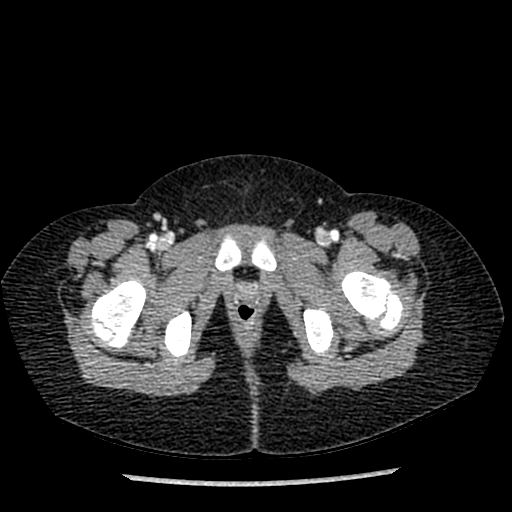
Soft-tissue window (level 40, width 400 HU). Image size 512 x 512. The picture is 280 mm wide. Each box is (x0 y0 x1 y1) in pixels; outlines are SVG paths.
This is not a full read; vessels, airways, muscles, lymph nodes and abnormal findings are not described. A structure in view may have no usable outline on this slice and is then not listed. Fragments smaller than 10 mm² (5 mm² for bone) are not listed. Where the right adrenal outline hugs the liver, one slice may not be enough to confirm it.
Transverse CT slice, male aged 5, IV and oral contrast given.
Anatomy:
Right proximal femur: outline M130 281L138 283L143 288V304L137 318L129 329L126 342L120 346H112L101 339L96 333L92 322V310L98 299L120 284Z; 7.1 cm². Prostate at outline M241 281H249L256 283L259 286L258 295L251 299L239 298L235 294L234 288L235 285Z; 1.2 cm². Rectum: outline M244 301H250L255 306L253 322L248 331L242 330L238 324L235 315L236 306Z; 1.5 cm². Left proximal femur at outline M352 272H363L387 282L389 290L398 297L401 304V314L394 328L390 330L380 328L379 322L383 318L382 314L376 317H369L355 308L342 286L345 277Z; 6.4 cm². Other bones at outline M184 312H186L191 319L190 343L187 349L188 350L184 354L175 356L166 346L165 332L170 321Z; outline M228 237L234 242L241 257L236 265L228 269L220 270L216 267L215 262L222 248V244Z; outline M260 242H262L265 245L273 258L275 267L272 269H266L253 263L252 261L253 251Z; outline M308 309L320 310L325 313L330 320V325L333 333L330 340V344L327 349L322 352L315 351L308 342L303 317L304 312Z; (375 315 382 322). The skin surface is at outline M233 154H259L293 160L321 172L348 190L405 198L430 208L449 221L478 254L501 303V324L495 344L472 389L429 415L370 441L297 457H274L261 453L221 458L159 454L92 433L57 415L40 393L20 354L1 298V275L23 246L54 220L84 208L129 201L181 166Z.